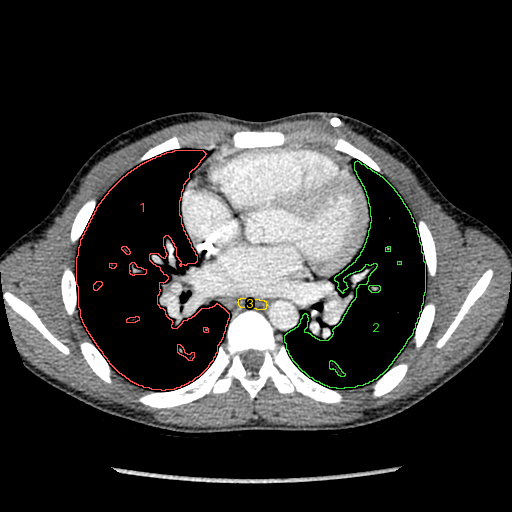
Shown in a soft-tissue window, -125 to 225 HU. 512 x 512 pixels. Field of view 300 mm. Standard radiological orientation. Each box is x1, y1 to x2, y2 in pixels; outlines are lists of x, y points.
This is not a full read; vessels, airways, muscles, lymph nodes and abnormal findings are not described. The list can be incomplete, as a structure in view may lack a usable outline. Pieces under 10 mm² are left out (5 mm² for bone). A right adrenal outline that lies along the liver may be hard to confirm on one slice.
Axial CT, male aged 12, IV and oral contrast given.
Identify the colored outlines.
1: right lung
2: left lung
3: esophagus
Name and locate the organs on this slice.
- Right lung: outline [174, 150, 203, 150, 206, 153, 189, 173, 179, 201, 181, 223, 197, 261, 180, 266, 171, 239, 167, 235, 163, 238, 165, 258, 157, 253, 149, 255, 149, 259, 168, 276, 165, 282, 159, 283, 157, 303, 172, 320, 173, 328, 201, 308, 216, 303, 229, 313, 229, 318, 208, 367, 180, 387, 161, 390, 138, 385, 119, 373, 86, 330, 78, 307, 76, 257, 80, 239, 108, 191, 140, 164] with a hole [132, 262, 146, 272, 131, 274, 129, 265] with a hole [178, 344, 185, 353, 194, 353, 191, 360, 177, 351]
- Heart: outline [262, 148, 303, 148, 322, 152, 348, 169, 363, 189, 367, 223, 361, 244, 345, 265, 326, 278, 333, 284, 333, 289, 304, 306, 273, 297, 207, 299, 198, 296, 189, 284, 190, 274, 202, 262, 182, 214, 186, 187, 197, 172, 214, 160]
- Esophagus: outline [240, 298, 264, 300, 266, 301, 267, 305, 265, 309, 240, 307, 237, 302]
- Spinal canal: outline [250, 350, 255, 350, 261, 353, 263, 357, 263, 362, 260, 368, 254, 371, 246, 369, 242, 363, 242, 355]
- Left lung: outline [357, 160, 382, 176, 409, 210, 425, 262, 425, 292, 413, 333, 388, 368, 363, 385, 336, 388, 314, 380, 298, 367, 286, 349, 284, 335, 296, 327, 306, 313, 308, 321, 304, 331, 320, 340, 327, 340, 355, 298, 356, 288, 367, 282, 377, 265, 366, 264, 361, 270, 346, 276, 343, 280, 348, 287, 343, 293, 337, 288, 334, 277, 360, 254, 371, 221, 368, 198, 354, 170] with a hole [331, 360, 345, 374, 343, 376, 329, 367]
- Bones: outline [7, 293, 30, 307, 44, 327, 67, 349, 67, 351, 61, 351, 35, 326, 19, 314, 6, 300, 5, 295]; outline [66, 272, 70, 272, 75, 281, 75, 304, 71, 312, 69, 312, 66, 309, 62, 296, 62, 279]; outline [90, 202, 94, 205, 93, 210, 81, 233, 77, 237, 73, 238, 72, 225, 74, 220, 80, 210]; outline [84, 344, 90, 344, 93, 346, 105, 360, 108, 368, 108, 380, 106, 381, 102, 379, 89, 365, 82, 352, 82, 346]; outline [221, 349, 226, 354, 228, 360, 218, 377, 220, 380, 227, 379, 229, 381, 229, 386, 225, 391, 217, 393, 211, 390, 187, 403, 171, 407, 154, 407, 143, 401, 145, 397, 151, 394, 171, 392, 191, 384, 206, 372, 216, 359, 218, 352]; outline [172, 138, 175, 138, 177, 140, 177, 147, 167, 149, 147, 158, 144, 157, 149, 150]; outline [245, 312, 256, 312, 268, 323, 271, 328, 274, 342, 271, 348, 249, 348, 235, 351, 230, 350, 228, 340, 228, 331, 230, 325, 238, 316]; outline [281, 349, 285, 351, 291, 362, 300, 372, 313, 382, 336, 393, 338, 399, 332, 402, 319, 401, 296, 389, 286, 393, 281, 392, 270, 375, 252, 396, 239, 379, 229, 372, 233, 360, 238, 358, 245, 371, 245, 378, 248, 380, 257, 380, 260, 377, 260, 369, 266, 356, 269, 355, 273, 358]; outline [240, 132, 277, 132, 283, 136, 283, 141, 278, 145, 263, 147, 238, 147, 235, 144, 234, 138]; outline [340, 140, 350, 144, 365, 154, 376, 164, 377, 167, 373, 168, 360, 159, 344, 151, 339, 150, 336, 147, 336, 145]; outline [397, 366, 405, 367, 404, 375, 392, 389, 382, 395, 378, 395, 376, 393, 376, 385, 390, 370]; outline [428, 306, 431, 306, 433, 308, 433, 321, 425, 339, 419, 345, 416, 342, 416, 329, 422, 312]; outline [421, 224, 423, 224, 429, 231, 435, 248, 435, 271, 433, 273, 429, 269, 424, 254, 422, 240, 420, 236]; outline [488, 271, 491, 272, 491, 277, 485, 290, 469, 307, 445, 342, 441, 346, 438, 345, 439, 340, 446, 333, 456, 318, 471, 290, 481, 277]
- Skin surface: outline [182, 112, 210, 112, 245, 120, 271, 120, 304, 112, 331, 112, 360, 120, 394, 139, 451, 202, 510, 245, 510, 299, 493, 339, 459, 373, 402, 413, 369, 425, 331, 431, 167, 431, 99, 411, 39, 378, 22, 359, 1, 300, 1, 251, 46, 216, 83, 164, 105, 143, 130, 128]